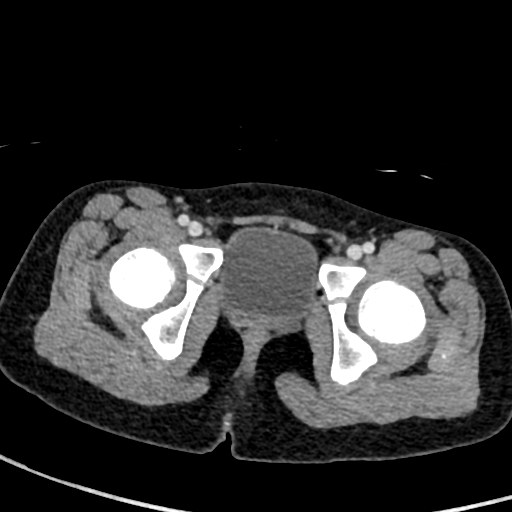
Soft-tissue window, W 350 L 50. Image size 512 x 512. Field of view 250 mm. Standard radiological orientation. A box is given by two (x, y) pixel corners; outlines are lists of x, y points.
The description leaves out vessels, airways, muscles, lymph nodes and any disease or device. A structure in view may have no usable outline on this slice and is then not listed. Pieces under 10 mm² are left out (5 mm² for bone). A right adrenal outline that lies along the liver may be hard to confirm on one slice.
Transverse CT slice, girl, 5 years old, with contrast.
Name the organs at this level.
Upper right femur, bladder, uterus with cervix, rectum and upper left femur.
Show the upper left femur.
Outline (383, 280) (395, 282) (413, 291) (423, 308) (425, 315) (423, 329) (416, 337) (404, 343) (389, 343) (379, 340) (366, 333) (359, 324) (358, 306) (364, 293) (372, 284).
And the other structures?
Upper right femur: outline (139, 248) (152, 249) (163, 255) (170, 263) (174, 273) (173, 283) (164, 297) (147, 307) (137, 307) (124, 302) (116, 295) (110, 284) (112, 266) (127, 253)
Bladder: outline (252, 227) (294, 234) (315, 248) (314, 299) (303, 315) (263, 318) (230, 311) (223, 306) (220, 279) (228, 244) (238, 231)
Uterus with cervix: (241, 319)-(276, 329)
Rectum: outline (245, 329) (262, 330) (266, 332) (266, 336) (262, 344) (254, 352) (249, 352) (246, 347) (243, 335) (243, 331)
Remaining bones: outline (190, 280) (198, 283) (201, 286) (201, 290) (187, 322) (181, 350) (175, 357) (166, 359) (156, 351) (142, 327) (144, 323) (155, 314) (176, 306) (185, 297) (186, 285); outline (184, 244) (206, 248) (217, 248) (220, 250) (221, 263) (205, 280) (201, 281) (187, 271) (186, 264) (182, 258) (179, 249); outline (324, 264) (358, 267) (363, 269) (365, 273) (347, 296) (330, 299) (327, 296) (324, 287) (319, 279) (319, 272); outline (338, 302) (343, 303) (345, 306) (343, 318) (346, 327) (363, 340) (375, 355) (375, 361) (372, 364) (357, 378) (345, 384) (339, 383) (331, 375) (334, 355) (334, 334) (329, 307) (331, 304)
Body surface (skin): outline (115, 179) (187, 188) (242, 182) (299, 186) (332, 194) (388, 216) (450, 232) (469, 241) (488, 258) (510, 291) (510, 425) (483, 441) (420, 457) (381, 462) (263, 463) (241, 459) (225, 450) (187, 453) (113, 435) (60, 413) (2, 378) (1, 287) (10, 277) (38, 226) (64, 197) (87, 184)